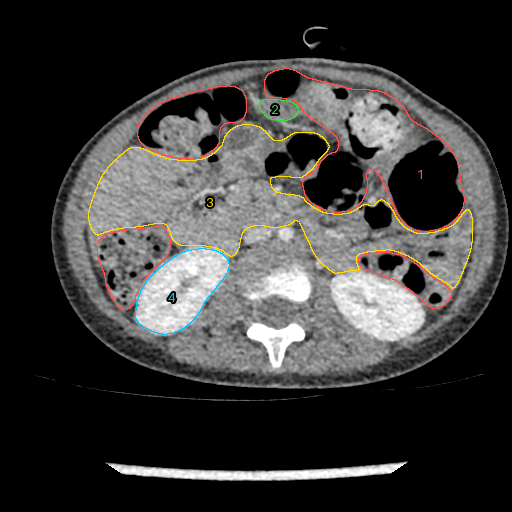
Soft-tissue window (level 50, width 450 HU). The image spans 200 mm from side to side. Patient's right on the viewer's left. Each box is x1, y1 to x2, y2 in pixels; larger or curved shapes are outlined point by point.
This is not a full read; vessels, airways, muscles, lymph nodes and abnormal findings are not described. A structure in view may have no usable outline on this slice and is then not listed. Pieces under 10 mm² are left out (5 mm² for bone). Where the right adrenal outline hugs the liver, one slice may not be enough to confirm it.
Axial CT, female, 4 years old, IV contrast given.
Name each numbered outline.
1: large bowel
2: stomach
3: small bowel
4: right kidney
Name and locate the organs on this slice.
Liver at x1=88 y1=231 x2=95 y2=258. The small bowel is at outline [241, 124, 259, 126, 274, 140, 281, 140, 294, 132, 314, 132, 326, 140, 329, 145, 327, 151, 305, 175, 270, 179, 277, 192, 299, 195, 323, 212, 347, 213, 382, 199, 405, 227, 417, 233, 427, 233, 452, 225, 468, 209, 472, 217, 472, 242, 455, 287, 407, 255, 388, 249, 360, 253, 356, 257, 358, 270, 334, 273, 317, 259, 296, 220, 280, 227, 248, 227, 232, 256, 210, 246, 180, 245, 172, 239, 163, 223, 117, 228, 98, 235, 93, 232, 88, 211, 95, 189, 107, 167, 125, 150, 140, 147, 170, 159, 201, 159, 222, 144, 230, 129]; area 41.1 cm². Large bowel: outline [158, 225, 163, 226, 167, 231, 170, 240, 169, 251, 143, 281, 133, 304, 127, 309, 122, 309, 115, 303, 106, 286, 104, 273, 97, 257, 98, 240, 110, 232]; outline [226, 85, 243, 91, 246, 112, 240, 121, 225, 123, 220, 128, 219, 143, 206, 155, 172, 157, 148, 149, 139, 141, 138, 124, 155, 105, 179, 95]; outline [283, 68, 347, 88, 378, 90, 396, 99, 413, 121, 438, 136, 455, 155, 464, 195, 458, 216, 439, 229, 412, 229, 397, 214, 380, 177, 372, 169, 366, 174, 365, 195, 353, 209, 332, 212, 311, 203, 304, 194, 302, 181, 327, 154, 337, 149, 338, 141, 331, 132, 307, 116, 295, 101, 265, 93, 266, 75]; outline [376, 252, 392, 252, 413, 261, 450, 289, 451, 295, 449, 300, 440, 307, 432, 308, 394, 279, 363, 269, 358, 263, 358, 258, 364, 254]; area 43.9 cm². Right kidney: outline [198, 248, 216, 250, 227, 258, 229, 267, 223, 279, 206, 299, 198, 314, 184, 328, 162, 334, 143, 327, 135, 318, 135, 308, 146, 280, 172, 257]; area 8.1 cm². Vertebral canal at x1=257 y1=297 x2=294 y2=328. The stomach is at x1=258 y1=99 x2=298 y2=120; area 1.1 cm². Left kidney at outline [350, 272, 378, 276, 408, 291, 423, 307, 423, 324, 413, 333, 394, 340, 378, 339, 356, 328, 339, 311, 330, 290, 331, 282, 336, 276]; area 7.1 cm². Bone at outline [254, 324, 262, 324, 274, 329, 281, 329, 291, 324, 296, 324, 302, 329, 303, 336, 301, 339, 294, 341, 288, 345, 285, 349, 280, 364, 278, 366, 274, 366, 270, 360, 269, 353, 266, 347, 261, 342, 251, 338, 248, 334, 249, 328]; x1=251 y1=269 x2=309 y2=301. Body surface (skin) at outline [299, 58, 328, 58, 389, 70, 451, 110, 478, 135, 510, 204, 507, 209, 510, 229, 507, 254, 510, 254, 510, 260, 489, 303, 471, 328, 436, 358, 403, 375, 358, 386, 290, 390, 216, 386, 168, 375, 123, 357, 103, 343, 80, 319, 56, 270, 51, 239, 52, 216, 68, 168, 84, 145, 108, 121, 187, 75, 236, 61].